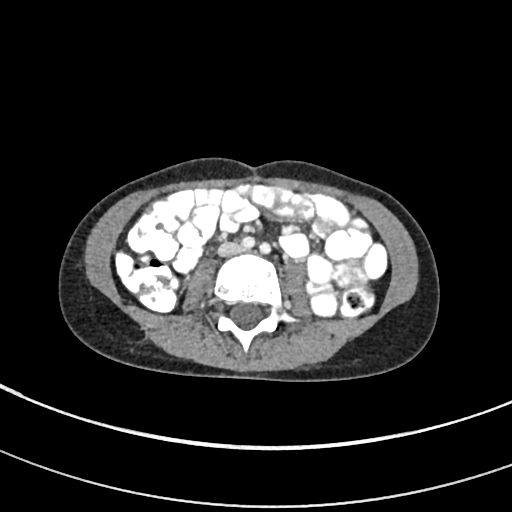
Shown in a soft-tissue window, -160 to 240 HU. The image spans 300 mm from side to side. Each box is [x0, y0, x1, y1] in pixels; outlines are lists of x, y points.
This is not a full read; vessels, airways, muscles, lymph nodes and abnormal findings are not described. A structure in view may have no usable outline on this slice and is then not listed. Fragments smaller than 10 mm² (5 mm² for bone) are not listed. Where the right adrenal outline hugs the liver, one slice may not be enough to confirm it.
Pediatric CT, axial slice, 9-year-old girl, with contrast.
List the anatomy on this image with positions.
- Small bowel: outline 244,183 312,192 340,201 368,224 372,239 384,246 387,253 385,271 370,285 343,288 337,301 337,313 332,317 318,317 312,310 306,291 308,259 290,258 278,242 279,235 308,234 310,226 303,222 258,218 235,232 215,233 191,272 186,276 178,273 171,263 181,247 178,229 197,207 220,206 226,190; area 43.4 cm²
- Large bowel: outline 192,188 222,188 221,203 196,206 177,228 175,233 179,248 170,261 170,267 179,281 177,303 172,311 159,313 141,303 124,286 116,270 115,254 136,220 152,202 172,192; outline 354,286 368,287 375,292 375,301 373,306 368,311 360,315 353,317 341,316 338,313 340,296 344,290; area 25.5 cm²
- Bone: outline 240,256 258,258 269,262 274,267 281,297 281,302 275,312 279,316 287,315 290,318 289,320 279,319 272,331 257,333 246,348 232,331 221,330 218,327 219,319 228,318 240,329 248,331 267,318 274,308 269,303 260,301 236,300 231,302 216,294 214,290 220,269 232,258
- Body surface (skin): outline 207,157 228,158 247,164 280,160 308,162 370,184 397,200 423,231 437,269 437,318 421,350 399,367 368,377 333,381 271,381 200,377 143,369 103,356 83,343 66,323 58,295 60,265 74,230 97,203 121,186 162,168